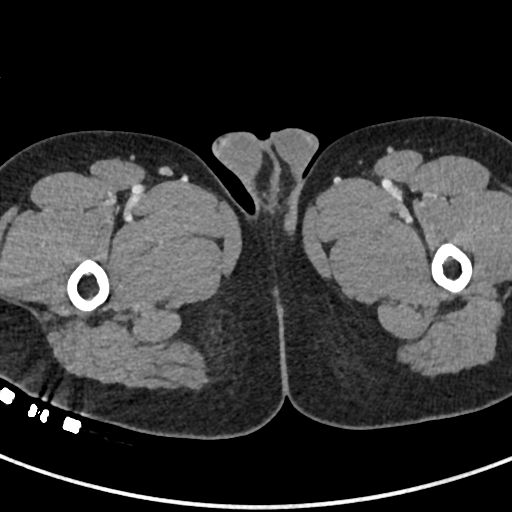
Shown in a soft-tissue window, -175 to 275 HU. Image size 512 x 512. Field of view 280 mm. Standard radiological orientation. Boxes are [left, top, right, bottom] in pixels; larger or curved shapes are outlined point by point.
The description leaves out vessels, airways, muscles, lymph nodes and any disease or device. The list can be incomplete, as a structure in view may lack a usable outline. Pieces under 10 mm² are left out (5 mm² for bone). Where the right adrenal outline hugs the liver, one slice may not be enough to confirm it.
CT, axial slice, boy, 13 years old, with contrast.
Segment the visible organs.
| Structure | Location |
|---|---|
| Gonads (testes) | [218, 132, 262, 179]; [273, 128, 315, 164] |
| Bones | [67, 259, 108, 310]; [431, 243, 472, 292] |
| Skin surface | outline 416,116 468,120 511,141 510,399 464,415 381,429 335,427 287,407 258,429 244,435 228,439 182,439 99,423 33,397 1,378 1,162 31,144 68,132 122,130 151,134 192,150 236,202 247,212 252,212 254,202 242,182 214,155 212,149 221,136 230,132 270,134 294,128 323,142 330,142 359,128 |